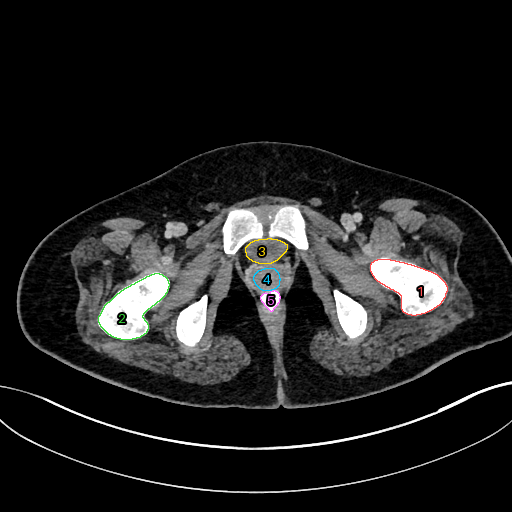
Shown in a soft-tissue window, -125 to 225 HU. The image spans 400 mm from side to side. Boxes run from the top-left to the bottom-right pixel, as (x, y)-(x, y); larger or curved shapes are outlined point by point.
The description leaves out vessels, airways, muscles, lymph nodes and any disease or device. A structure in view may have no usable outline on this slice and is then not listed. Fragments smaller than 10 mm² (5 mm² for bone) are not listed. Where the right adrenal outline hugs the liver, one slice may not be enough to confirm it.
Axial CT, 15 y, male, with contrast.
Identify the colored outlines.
1: left proximal femur
2: right proximal femur
3: urinary bladder
4: prostate
5: rectum
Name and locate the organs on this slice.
Right proximal femur at outline (154, 273) (165, 276) (169, 286) (165, 295) (142, 316) (148, 324) (146, 333) (132, 339) (120, 339) (108, 334) (98, 322) (98, 316) (104, 305) (124, 288). Urinary bladder at (245, 238)-(287, 263). The prostate is at (253, 268)-(280, 290). Rectum: (260, 290)-(280, 311). Left proximal femur: outline (377, 259) (404, 262) (437, 274) (447, 286) (445, 297) (439, 305) (425, 313) (411, 315) (403, 312) (401, 309) (401, 296) (377, 281) (370, 271) (371, 262). Other bones: (176, 295)-(207, 346); (223, 210)-(262, 254); (270, 207)-(308, 249); (334, 290)-(366, 337). The skin surface is at outline (247, 142) (283, 142) (319, 148) (424, 182) (467, 202) (487, 220) (510, 250) (511, 336) (462, 353) (398, 387) (342, 403) (297, 409) (192, 407) (171, 403) (100, 381) (48, 355) (28, 340) (18, 320) (18, 284) (31, 254) (50, 232) (87, 208) (194, 156).